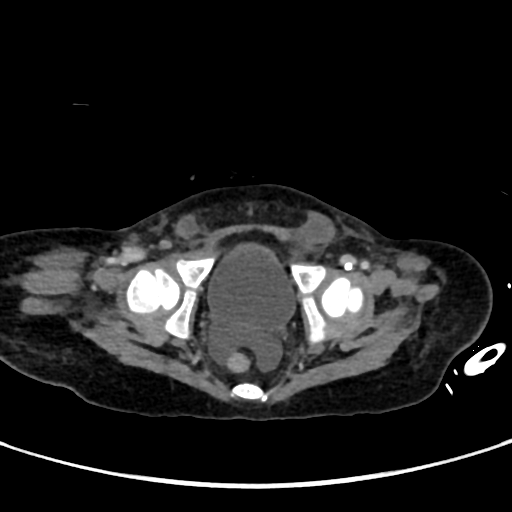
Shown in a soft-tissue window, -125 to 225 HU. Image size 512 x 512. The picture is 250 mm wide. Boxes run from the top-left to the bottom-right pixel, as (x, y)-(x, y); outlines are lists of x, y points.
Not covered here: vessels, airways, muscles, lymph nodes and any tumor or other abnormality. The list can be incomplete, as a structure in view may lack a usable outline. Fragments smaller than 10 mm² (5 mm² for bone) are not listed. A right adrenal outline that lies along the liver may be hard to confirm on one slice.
Pediatric CT, axial slice, male aged 2, with contrast.
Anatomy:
Right femoral head at (127, 269)-(179, 312). Urinary bladder at outline (244, 243) (254, 243) (268, 249) (291, 286) (294, 310) (287, 322) (276, 329) (234, 325) (221, 321) (210, 311) (210, 279) (221, 260) (232, 249). Rectum at (227, 352)-(250, 372). The left femoral head is at (322, 277)-(362, 317). Other bones: outline (188, 291) (194, 293) (194, 298) (188, 316) (186, 336) (180, 337) (167, 330) (166, 323) (180, 308) (184, 301) (184, 295); (177, 259)-(213, 287); (233, 384)-(266, 400); (292, 265)-(324, 292); outline (307, 298) (311, 298) (313, 300) (315, 307) (323, 321) (323, 326) (321, 328) (323, 334) (322, 337) (317, 340) (313, 340) (311, 338) (312, 326) (310, 324) (304, 306) (304, 300). The skin surface is at outline (252, 184) (279, 184) (300, 190) (384, 234) (402, 239) (425, 238) (446, 242) (468, 252) (479, 262) (493, 292) (489, 319) (472, 343) (451, 361) (438, 387) (425, 400) (393, 413) (326, 416) (297, 421) (256, 423) (185, 416) (148, 417) (93, 407) (60, 387) (37, 381) (1, 364) (1, 234) (60, 226) (120, 228) (199, 192).